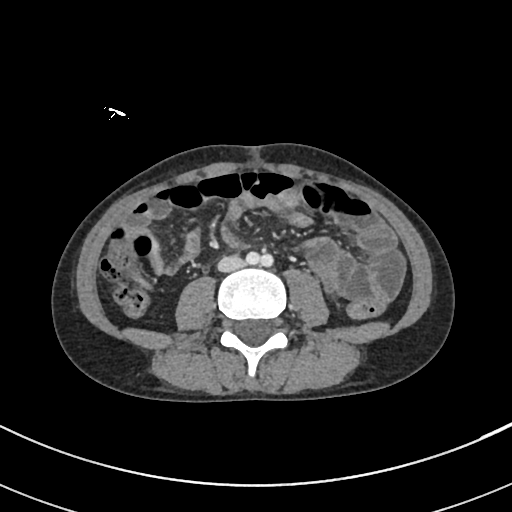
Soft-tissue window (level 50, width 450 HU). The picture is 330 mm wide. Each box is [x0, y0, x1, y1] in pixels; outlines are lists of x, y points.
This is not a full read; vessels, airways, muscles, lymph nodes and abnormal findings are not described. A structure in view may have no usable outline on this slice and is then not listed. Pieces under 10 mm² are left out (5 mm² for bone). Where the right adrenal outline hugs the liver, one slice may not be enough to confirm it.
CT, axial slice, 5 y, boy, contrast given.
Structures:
Large intestine: outline 116,226 123,227 130,236 145,233 153,240 151,253 137,261 137,267 129,279 134,286 142,289 150,298 145,313 139,317 129,317 114,301 113,293 117,285 107,279 99,268 99,261 108,250 110,233; [346, 299, 386, 319]; 14.9 cm²
Small intestine: outline 237,171 269,171 326,182 366,202 390,226 405,259 405,274 395,297 386,302 378,298 335,299 331,296 294,246 314,236 326,235 362,263 367,260 367,255 356,245 355,231 351,227 336,223 332,217 316,211 310,215 313,219 310,225 299,227 281,222 267,207 246,209 231,225 231,230 252,247 230,248 220,234 220,225 229,203 223,198 212,199 192,210 174,207 167,216 151,220 148,227 157,237 159,254 165,266 183,252 187,233 198,226 200,228 199,254 186,261 173,275 157,275 150,264 155,240 147,231 130,234 120,223 122,218 160,190; [132, 270, 153, 290]; 66.6 cm²
Bones: outline 251,269 273,274 282,283 285,291 285,307 275,317 235,319 228,317 219,308 218,295 222,282 234,272; outline 225,331 230,332 237,337 241,342 251,348 256,348 263,345 273,335 278,332 281,332 286,337 287,343 282,348 272,348 266,351 258,360 255,367 255,372 251,376 248,372 248,361 246,357 238,349 231,346 225,346 220,341 222,334
Skin surface: outline 275,143 312,146 347,160 395,194 430,229 447,260 454,290 451,325 431,359 411,375 380,389 294,401 149,399 107,387 78,368 64,351 56,334 51,298 60,258 82,221 125,182 174,154 215,144 259,146